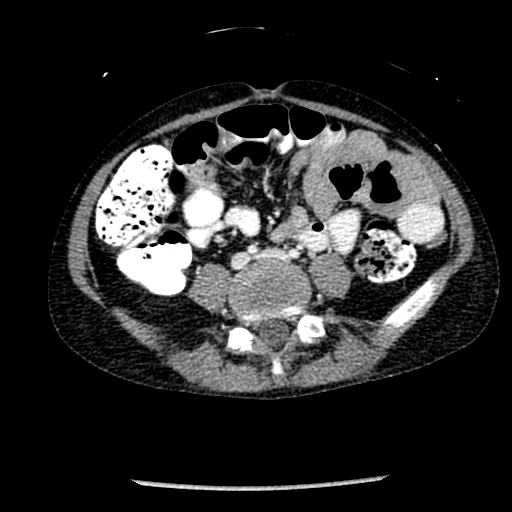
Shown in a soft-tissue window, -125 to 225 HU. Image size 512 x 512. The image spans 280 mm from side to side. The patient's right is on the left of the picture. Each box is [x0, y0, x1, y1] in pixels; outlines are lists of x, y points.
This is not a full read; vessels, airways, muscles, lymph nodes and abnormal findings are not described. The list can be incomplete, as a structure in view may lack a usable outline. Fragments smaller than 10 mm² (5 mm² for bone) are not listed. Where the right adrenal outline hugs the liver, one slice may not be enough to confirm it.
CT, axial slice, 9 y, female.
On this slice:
- Large intestine: outline 166,139 171,160 185,177 184,188 178,197 177,228 192,247 191,263 181,270 185,286 173,294 156,293 125,274 116,262 121,250 101,239 95,227 96,205 129,155 138,148 160,144; outline 373,219 389,221 401,237 413,243 416,259 407,275 393,281 375,282 365,278 356,270 353,259 358,250 360,234 364,226
- Small intestine: outline 262,102 280,102 287,106 298,104 319,110 328,121 339,122 348,132 356,128 366,129 378,135 388,148 416,158 426,168 439,192 439,205 444,217 442,233 428,242 417,243 400,233 393,218 373,213 360,202 341,201 334,207 333,214 357,207 361,215 350,252 344,254 332,247 315,251 289,237 279,243 271,241 270,234 291,213 291,200 305,208 310,221 318,219 302,194 302,178 307,166 292,182 287,178 290,159 299,149 295,145 284,154 274,147 268,161 256,169 238,169 216,154 209,157 207,161 216,167 215,180 221,189 223,208 239,204 253,207 260,217 260,230 254,236 247,236 237,226 230,225 215,232 205,248 195,246 185,233 189,226 182,214 187,179 173,161 171,141 193,122 212,120 232,108
- Skeleton: [228, 327, 252, 350]; [273, 361, 280, 373]; [284, 307, 299, 314]; [297, 315, 324, 341]; outline 428,281 430,281 434,285 432,287 433,289 431,291 431,295 429,296 429,298 419,309 400,325 395,325 391,322 386,323 387,319
- Outer skin contour: outline 293,80 328,82 384,104 434,142 460,174 485,218 499,268 496,304 480,335 451,355 407,373 332,391 275,400 216,397 147,387 106,373 77,355 61,339 52,322 48,307 48,269 64,209 93,160 129,124 181,94 218,83 238,82 269,88